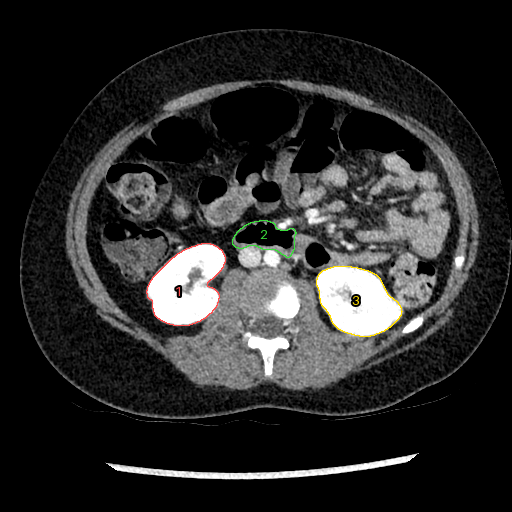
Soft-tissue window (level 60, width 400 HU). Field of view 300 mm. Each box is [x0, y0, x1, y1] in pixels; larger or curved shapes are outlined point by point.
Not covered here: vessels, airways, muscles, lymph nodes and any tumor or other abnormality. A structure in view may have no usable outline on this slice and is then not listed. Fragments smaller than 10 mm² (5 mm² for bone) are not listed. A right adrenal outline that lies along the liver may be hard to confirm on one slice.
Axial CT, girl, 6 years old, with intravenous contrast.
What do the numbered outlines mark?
1: right kidney
2: duodenum
3: left kidney
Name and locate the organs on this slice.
Spinal canal: [253, 315, 283, 338]. Duodenum: [232, 220, 296, 257]. The small intestine is at outline 315,98 329,100 342,114 363,108 389,116 419,140 429,168 441,177 451,215 451,225 437,258 422,257 399,243 364,242 353,236 357,229 382,228 385,225 383,212 387,208 396,207 409,215 411,202 419,193 415,188 408,192 391,189 377,196 371,195 370,188 386,173 377,151 357,150 343,154 339,161 349,173 347,185 325,190 314,203 304,208 293,209 286,204 282,182 272,164 280,151 279,144 295,129; outline 301,233 317,239 338,252 389,250 391,254 385,261 374,265 337,263 318,269 312,269 306,265 296,250 296,237. The large intestine is at outline 171,114 197,116 207,132 210,149 198,163 159,166 172,177 176,193 189,201 190,214 177,220 169,215 168,205 161,210 155,225 172,234 171,252 142,283 130,284 123,280 120,270 105,257 100,246 100,224 116,208 114,196 104,185 103,173 116,160 136,159 139,156 135,146 137,137; outline 254,84 288,90 300,104 294,127 274,144 277,151 269,166 281,185 282,200 272,213 262,213 253,206 234,224 214,229 206,224 194,200 196,187 211,173 229,177 239,156 248,147 243,143 227,144 221,139 208,116 209,103 218,94; [388, 251, 437, 307]. The right kidney is at outline 201,243 217,246 225,256 223,267 207,283 219,294 217,305 205,318 195,323 166,323 154,315 152,301 146,293 147,286 152,277 177,253. The left kidney is at outline 333,266 357,267 376,274 387,293 400,305 402,311 399,318 384,331 370,336 354,335 338,329 321,305 316,285 318,274. The bones are at outline 248,332 253,336 265,339 282,337 285,338 289,344 286,348 278,348 275,351 273,355 272,372 269,375 266,375 265,373 265,364 261,351 258,348 252,348 248,345 248,338 245,335; [267, 284, 299, 318]; [403, 317, 422, 332]; [455, 256, 463, 267]. Skin surface at outline 253,28 303,30 356,40 400,58 432,80 476,131 497,173 510,213 510,284 485,336 453,373 400,403 368,415 317,415 263,408 206,419 161,420 120,411 96,401 68,381 46,358 32,333 20,288 20,252 32,198 73,122 117,75 138,61 181,42 219,32.